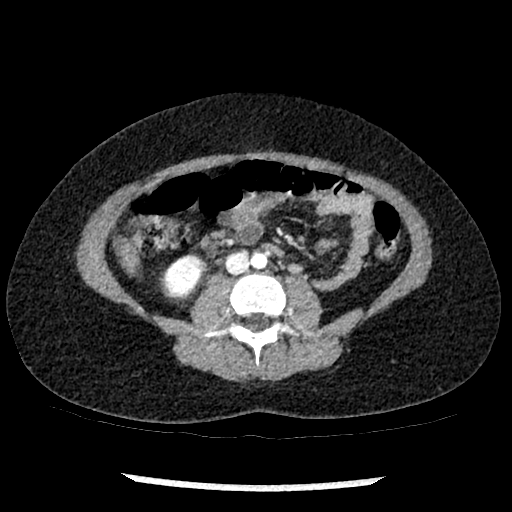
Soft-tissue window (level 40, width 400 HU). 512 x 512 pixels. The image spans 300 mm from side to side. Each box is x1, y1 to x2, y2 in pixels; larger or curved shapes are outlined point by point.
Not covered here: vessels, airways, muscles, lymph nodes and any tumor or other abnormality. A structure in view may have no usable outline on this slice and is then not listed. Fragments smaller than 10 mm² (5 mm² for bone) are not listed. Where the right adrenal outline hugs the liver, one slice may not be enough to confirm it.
Axial CT, 8 y, female, with intravenous contrast.
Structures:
[{"structure": "liver", "location": ["outline [116, 230, 121, 232, 132, 242, 137, 252, 141, 272, 140, 276, 136, 279, 133, 279, 126, 274, 111, 244, 110, 235]"]},
{"structure": "small bowel", "location": ["outline [241, 158, 262, 158, 324, 170, 366, 188, 373, 197, 370, 218, 374, 232, 354, 279, 331, 291, 317, 290, 311, 282, 313, 277, 330, 277, 346, 259, 351, 226, 344, 214, 317, 217, 308, 203, 287, 202, 266, 211, 260, 217, 265, 227, 264, 235, 251, 245, 243, 245, 229, 228, 198, 212, 197, 202, 211, 181]", "x1=257 y1=242 x2=283 y2=257", "x1=287 y1=262 x2=304 y2=274", "x1=313 y1=236 x2=340 y2=254"]},
{"structure": "large bowel", "location": ["outline [194, 170, 208, 173, 211, 179, 200, 193, 188, 217, 192, 230, 190, 246, 151, 258, 144, 257, 125, 228, 124, 217, 129, 203, 164, 180]", "x1=372 y1=200 x2=402 y2=262"]},
{"structure": "right kidney", "location": ["x1=161 y1=254 x2=207 y2=300"]},
{"structure": "bone", "location": ["x1=206 y1=330 x2=224 y2=336", "outline [275, 324, 279, 324, 281, 328, 286, 326, 287, 328, 284, 331, 280, 328, 278, 329, 276, 333, 276, 340, 274, 342, 268, 342, 260, 348, 257, 363, 255, 360, 256, 357, 254, 349, 247, 342, 240, 341, 229, 330, 232, 325, 238, 325, 253, 333, 259, 333, 270, 328]", "x1=230 y1=275 x2=285 y2=315"]},
{"structure": "body surface (skin)", "location": ["outline [233, 92, 287, 93, 347, 108, 397, 137, 455, 193, 487, 246, 501, 301, 493, 344, 479, 368, 463, 383, 429, 401, 374, 415, 304, 419, 250, 413, 204, 423, 163, 425, 128, 421, 76, 406, 57, 396, 31, 373, 10, 325, 6, 288, 16, 252, 38, 208, 83, 156, 123, 128, 173, 106]"]}]